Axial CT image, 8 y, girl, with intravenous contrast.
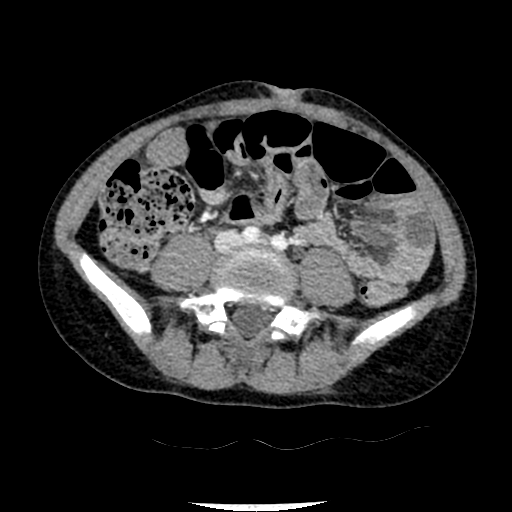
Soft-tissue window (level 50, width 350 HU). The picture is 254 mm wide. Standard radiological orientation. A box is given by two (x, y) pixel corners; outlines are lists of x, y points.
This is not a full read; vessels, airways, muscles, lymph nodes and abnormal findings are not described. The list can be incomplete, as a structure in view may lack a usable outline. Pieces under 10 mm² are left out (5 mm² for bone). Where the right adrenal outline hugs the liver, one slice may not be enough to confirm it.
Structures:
- Small bowel: outline (270, 108) (297, 112) (310, 119) (311, 156) (333, 184) (348, 185) (368, 180) (391, 155) (402, 163) (417, 185) (435, 228) (433, 256) (417, 282) (398, 285) (379, 277) (359, 278) (331, 246) (312, 244) (292, 233) (292, 227) (299, 219) (294, 214) (297, 191) (293, 183) (295, 163) (292, 152) (287, 148) (271, 150) (260, 166) (238, 166) (226, 161) (230, 196) (214, 205) (202, 199) (183, 169) (191, 152) (186, 124) (222, 117) (244, 117)
- Large bowel: outline (174, 126) (184, 128) (190, 151) (181, 164) (171, 167) (188, 181) (195, 208) (188, 224) (162, 244) (146, 274) (127, 271) (111, 263) (100, 251) (97, 238) (98, 193) (121, 160) (129, 156) (144, 158) (148, 142) (165, 128); outline (276, 150) (287, 150) (293, 160) (287, 203) (281, 217) (270, 224) (238, 225) (227, 223) (224, 219) (224, 212) (231, 198) (237, 193) (249, 192) (260, 202) (263, 200) (266, 160); outline (315, 120) (323, 120) (357, 132) (380, 143) (387, 150) (386, 158) (367, 179) (350, 183) (335, 183) (325, 174) (319, 162) (312, 155) (311, 134); (357, 279)-(408, 307)
- Bone: outline (84, 255) (86, 255) (142, 308) (150, 325) (149, 331) (134, 331) (125, 322) (106, 295) (89, 280) (80, 262); outline (224, 287) (239, 291) (243, 295) (236, 300) (227, 300) (223, 303) (226, 319) (221, 321) (224, 324) (222, 332) (211, 330) (209, 328) (209, 323) (201, 322) (198, 319) (197, 314) (193, 310) (189, 310) (183, 307) (181, 304) (186, 299) (199, 298) (202, 296) (215, 294) (219, 288); (264, 296)-(283, 305); (271, 306)-(308, 334); (272, 332)-(281, 337); outline (408, 307) (412, 309) (412, 317) (392, 332) (380, 339) (375, 339) (373, 342) (368, 338) (366, 338) (363, 341) (356, 340) (365, 330) (375, 323)
- Body surface (skin): outline (243, 80) (288, 88) (320, 89) (351, 100) (415, 151) (436, 172) (456, 201) (467, 224) (475, 254) (474, 315) (467, 343) (456, 366) (439, 385) (424, 395) (406, 403) (375, 408) (339, 405) (264, 408) (204, 403) (121, 385) (88, 365) (56, 331) (40, 292) (38, 253) (50, 207) (69, 176) (100, 145) (134, 122) (202, 90)